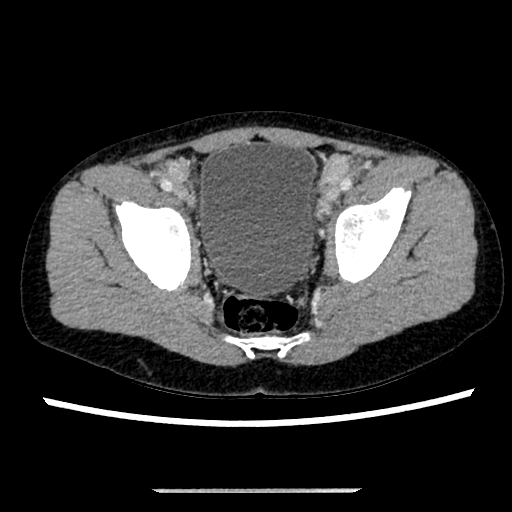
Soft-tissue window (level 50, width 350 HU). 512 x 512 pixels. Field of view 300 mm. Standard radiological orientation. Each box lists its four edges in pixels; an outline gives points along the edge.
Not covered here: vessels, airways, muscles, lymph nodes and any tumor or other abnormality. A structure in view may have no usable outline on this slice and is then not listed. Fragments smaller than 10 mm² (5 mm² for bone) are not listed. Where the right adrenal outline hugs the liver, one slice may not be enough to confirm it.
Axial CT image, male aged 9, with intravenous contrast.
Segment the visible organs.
[{"structure": "urinary bladder", "location": ["outline (252, 141) (301, 147) (313, 156) (317, 164) (309, 196) (313, 228) (309, 268) (298, 282) (272, 294) (251, 293) (223, 282) (208, 259) (200, 233) (199, 196) (204, 160) (225, 146)"]},
{"structure": "rectum", "location": ["outline (228, 292) (288, 300) (298, 308) (298, 321) (287, 332) (257, 335) (232, 333) (222, 326) (220, 320) (220, 302) (224, 294)"]},
{"structure": "bones", "location": ["outline (125, 201) (151, 209) (170, 208) (184, 221) (189, 236) (190, 266) (184, 280) (175, 289) (162, 289) (154, 284) (136, 265) (126, 249) (116, 212) (116, 206)", "outline (305, 333) (308, 335) (309, 338) (307, 340) (303, 340) (300, 343) (296, 343) (293, 345) (282, 357) (278, 355) (280, 351) (279, 347) (265, 349) (253, 346) (249, 349) (254, 355) (251, 358) (240, 346) (226, 340) (228, 336) (239, 339) (264, 337) (290, 338)", "outline (398, 187) (405, 192) (409, 191) (410, 196) (389, 251) (368, 276) (356, 282) (344, 279) (339, 272) (335, 253) (335, 226) (338, 217) (346, 209) (355, 205) (374, 203)"]},
{"structure": "skin surface", "location": ["outline (249, 110) (298, 112) (394, 134) (431, 148) (457, 166) (481, 195) (499, 239) (504, 290) (493, 320) (454, 352) (423, 369) (377, 387) (328, 397) (212, 399) (179, 395) (128, 381) (56, 353) (39, 343) (30, 333) (22, 314) (20, 275) (32, 223) (52, 188) (79, 162) (111, 144) (203, 116)"]}]